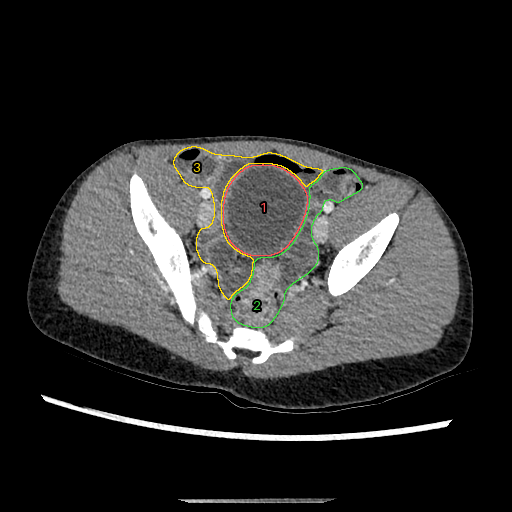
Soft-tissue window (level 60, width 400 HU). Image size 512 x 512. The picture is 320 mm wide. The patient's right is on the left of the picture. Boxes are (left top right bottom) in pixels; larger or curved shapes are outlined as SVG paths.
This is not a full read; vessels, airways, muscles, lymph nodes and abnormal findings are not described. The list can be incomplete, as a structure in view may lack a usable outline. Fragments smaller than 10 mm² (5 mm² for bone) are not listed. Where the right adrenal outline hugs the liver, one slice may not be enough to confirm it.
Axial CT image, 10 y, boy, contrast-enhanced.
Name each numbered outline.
1: urinary bladder
2: large intestine
3: small intestine
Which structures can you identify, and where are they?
- Small intestine: outline M191 146L215 154L242 157L271 152L304 166L323 170L307 186L286 168L271 163H249L230 179L221 201L223 232L227 241L241 253L250 256L253 262L248 281L229 299L218 286L215 268L203 262L196 250L199 230L207 227L214 216L212 194L207 187L185 183L173 164L176 154Z
- Large intestine: outline M339 167L351 169L361 181L362 188L339 202L330 199L324 202L311 226V235L318 249L317 263L286 290L278 313L268 325L251 327L238 323L232 317L230 303L233 296L250 281L254 261L260 257L278 255L289 247L308 211L309 187L324 171Z
- Urinary bladder: outline M262 164L280 167L293 175L306 192L307 204L303 220L285 248L271 255H250L236 248L228 239L223 224V203L234 177L248 166Z
- Bones: outline M134 174L141 178L158 213L182 242L196 306L193 323L183 316L174 293L133 221L129 184Z; outline M202 313H204L207 316L211 323L212 329L216 337V340L214 342L207 341L206 335L200 329L198 320Z; outline M237 327L260 331L272 347H275L286 340H291L293 343V347L289 351L270 354L264 362L254 363L252 360L261 354L259 350L233 346L231 350L236 356L231 359L224 353L223 348L218 342H227L233 335V331Z; outline M391 213L397 214L399 220L380 258L351 288L342 294L333 295L329 291L327 279L331 265L339 251Z
- Skin surface: outline M208 136H267L300 140L396 170L417 181L453 223L469 265L473 322L469 346L459 364L420 385L372 401L321 409H280L251 403L216 389L177 385L128 371L80 353L43 334L28 309V281L48 220L69 186L100 158L129 142L167 138L189 140Z